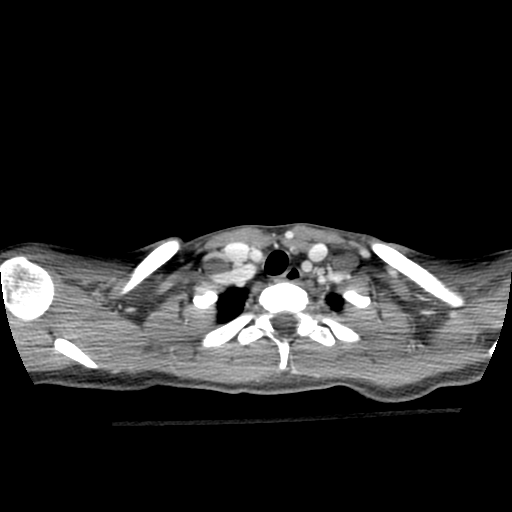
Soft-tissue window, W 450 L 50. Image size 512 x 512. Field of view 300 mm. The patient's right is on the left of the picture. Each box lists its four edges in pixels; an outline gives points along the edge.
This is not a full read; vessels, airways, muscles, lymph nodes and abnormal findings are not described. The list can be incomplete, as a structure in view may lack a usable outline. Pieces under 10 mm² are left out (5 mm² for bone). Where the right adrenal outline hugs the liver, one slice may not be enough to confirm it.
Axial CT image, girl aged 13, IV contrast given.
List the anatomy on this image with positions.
- Spinal canal: outline (280, 312) (289, 312) (297, 317) (298, 324) (293, 334) (283, 336) (279, 334) (272, 326) (271, 319)
- Right lung: outline (237, 288) (240, 288) (245, 291) (245, 296) (243, 298) (243, 304) (241, 306) (241, 309) (233, 317) (229, 319) (222, 319) (220, 317) (220, 309) (218, 304) (220, 297) (226, 294) (228, 291); about 2.2 cm² on this slice
- Left lung: left=330, top=296, right=340, bottom=307
- Esophagus: left=284, top=265, right=300, bottom=281
- Skeleton: outline (16, 257) (23, 257) (43, 269) (50, 277) (54, 288) (53, 298) (47, 309) (30, 320) (23, 320) (14, 315) (5, 303) (1, 266) (7, 260); outline (58, 338) (66, 339) (78, 347) (97, 366) (88, 367) (60, 352) (56, 352) (54, 349) (54, 342); outline (172, 241) (176, 242) (178, 246) (177, 250) (161, 265) (132, 288) (123, 293) (123, 288) (132, 277) (136, 268) (144, 259) (159, 246); outline (206, 290) (211, 293) (214, 293) (217, 297) (209, 307) (204, 310) (201, 310) (196, 308) (193, 303) (193, 299) (196, 295) (201, 295); outline (281, 282) (292, 283) (306, 293) (308, 302) (301, 311) (316, 319) (319, 326) (330, 332) (335, 340) (331, 346) (326, 346) (308, 335) (299, 334) (297, 332) (299, 318) (295, 313) (285, 310) (274, 313) (268, 319) (273, 329) (271, 333) (273, 337) (281, 343) (285, 341) (289, 347) (286, 365) (283, 369) (279, 367) (278, 345) (266, 334) (252, 342) (241, 344) (238, 340) (240, 333) (238, 331) (222, 346) (204, 346) (203, 341) (207, 334) (240, 316) (249, 314) (253, 316) (243, 326) (244, 329) (254, 325) (256, 318) (268, 314) (269, 312) (259, 302) (259, 297) (264, 289); outline (322, 318) (330, 318) (339, 324) (349, 328) (357, 334) (358, 339) (351, 342) (339, 339) (334, 334) (331, 328) (322, 321); outline (349, 289) (355, 290) (360, 295) (367, 296) (370, 300) (370, 303) (364, 308) (359, 308) (355, 306) (348, 301) (343, 295); outline (374, 244) (381, 244) (393, 248) (417, 264) (432, 275) (450, 292) (459, 297) (462, 301) (461, 304) (454, 306) (444, 301) (427, 291) (399, 270) (392, 267) (374, 251) (372, 247)
- Outer skin contour: outline (296, 222) (362, 232) (445, 258) (468, 258) (510, 250) (511, 281) (505, 312) (481, 376) (468, 385) (440, 387) (410, 401) (382, 403) (343, 386) (281, 394) (223, 393) (164, 386) (139, 391) (108, 391) (43, 385) (35, 382) (27, 371) (12, 334) (8, 313) (0, 300) (0, 252) (3, 248) (19, 243) (44, 242) (85, 252) (116, 254) (151, 244) (171, 232) (195, 238) (241, 224)